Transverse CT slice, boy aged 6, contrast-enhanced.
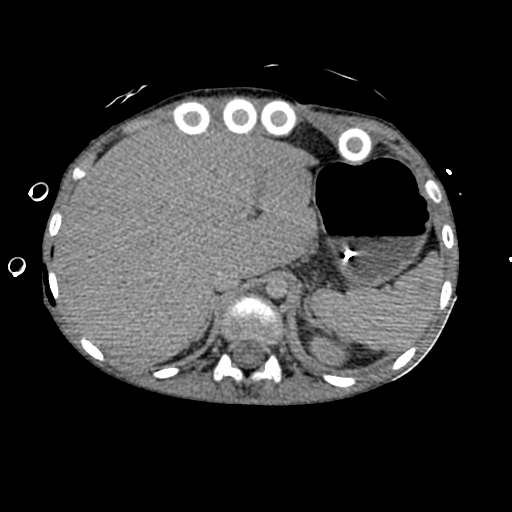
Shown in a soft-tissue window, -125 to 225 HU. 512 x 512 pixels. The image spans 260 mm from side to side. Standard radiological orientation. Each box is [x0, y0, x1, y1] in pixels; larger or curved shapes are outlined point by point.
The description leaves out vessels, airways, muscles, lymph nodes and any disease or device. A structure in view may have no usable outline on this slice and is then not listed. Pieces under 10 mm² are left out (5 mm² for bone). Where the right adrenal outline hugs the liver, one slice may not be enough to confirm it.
Anatomy:
Liver: outline 160,126 171,127 187,137 213,133 256,136 291,146 314,157 317,163 306,170 311,180 308,204 315,216 315,232 309,249 299,258 248,275 218,294 201,323 177,351 155,361 136,362 106,352 75,324 62,301 55,250 68,202 87,173 133,133
Right adrenal gland: outline 208,319 209,324 207,328 197,340 194,340 198,331
Spinal canal: [233, 339, 265, 367]
Left adrenal gland: outline 304,299 307,302 309,314 318,323 328,330 331,333 331,336 314,326 312,326 309,329 305,328 306,321 303,309
Left kidney: [309, 336, 346, 364]
Spleen: outline 432,251 439,264 435,307 427,327 407,349 398,352 374,349 339,334 313,314 311,299 317,291 386,290
Stomach: outline 378,155 398,158 413,170 429,207 429,229 419,252 402,270 378,283 350,283 338,271 313,201 315,174 327,162 362,162
Bones: [49, 214, 61, 235]; [49, 273, 58, 297]; [81, 339, 102, 359]; [154, 367, 177, 377]; outline 224,355 229,358 231,363 237,366 237,369 246,379 262,366 264,367 266,362 273,356 281,371 280,378 277,381 272,376 269,378 262,377 250,383 240,381 231,375 223,375 219,379 216,379 214,376 214,371; outline 247,298 257,300 268,307 274,314 274,320 272,321 267,318 252,318 248,316 229,318 228,316 232,309 239,302; [268, 340, 273, 349]; [324, 375, 353, 386]; [394, 348, 414, 369]; [426, 181, 439, 201]; [440, 282, 451, 307]; [442, 226, 453, 247]
Skin surface: outline 227,86 266,88 304,102 381,118 413,144 440,180 449,200 457,235 459,266 455,300 433,346 413,368 397,379 359,395 315,404 267,406 194,401 148,391 108,375 84,358 55,323 47,300 42,240 54,194 69,164 105,130 160,100 189,90